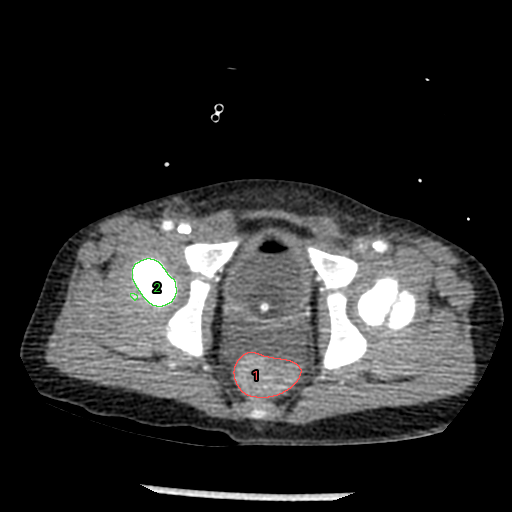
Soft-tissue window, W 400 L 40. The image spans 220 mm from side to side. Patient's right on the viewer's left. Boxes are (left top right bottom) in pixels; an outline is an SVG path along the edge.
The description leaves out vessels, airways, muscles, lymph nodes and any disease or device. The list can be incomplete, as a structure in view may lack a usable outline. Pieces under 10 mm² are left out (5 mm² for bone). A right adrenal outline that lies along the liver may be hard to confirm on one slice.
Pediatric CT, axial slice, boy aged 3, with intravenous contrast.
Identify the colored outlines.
1: rectum
2: right femoral head
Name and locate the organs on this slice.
- Right femoral head: (132 258 176 306); 2.9 cm²
- Urinary bladder: outline M270 228L284 230L298 241L309 269L310 293L304 306L293 316L277 322H260L244 317L228 303L224 284L232 262L247 240L257 232Z; 11.7 cm²
- Rectum: (233 352 301 397); 4.4 cm²
- Left femoral head: (357 278 415 329); 3.8 cm²
- Other bones: outline M196 279L209 285L201 311L200 329L202 349L201 354L197 356L177 347L167 336L169 321L177 311L187 304L190 298V285Z; (185 241 237 277); (308 248 357 288); outline M337 292L346 299L345 315L366 341V349L356 360L329 369L324 365L325 354L331 335L330 310L327 298L329 295Z
- Skin surface: outline M252 178L298 181L342 193L431 230L461 247L487 270L501 301L499 331L475 386L442 428L422 437L381 443L254 445L200 430L154 427L97 415L58 401L38 387L24 361L23 338L48 270L70 237L88 224L136 204L209 184Z